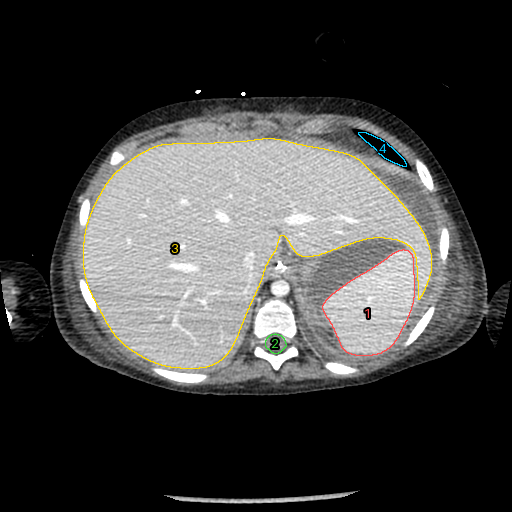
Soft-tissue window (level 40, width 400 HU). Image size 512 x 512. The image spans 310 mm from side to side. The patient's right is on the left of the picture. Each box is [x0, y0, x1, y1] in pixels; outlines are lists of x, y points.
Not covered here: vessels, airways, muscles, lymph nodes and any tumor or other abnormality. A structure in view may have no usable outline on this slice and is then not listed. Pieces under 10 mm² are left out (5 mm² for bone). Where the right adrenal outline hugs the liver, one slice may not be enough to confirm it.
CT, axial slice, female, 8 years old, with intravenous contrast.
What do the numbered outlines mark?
1: spleen
2: spinal canal
3: liver
4: left lung
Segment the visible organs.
| Organ or tissue | Where |
|---|---|
| Liver | outline 262,138 334,150 359,159 398,198 425,235 431,253 431,272 422,295 418,299 415,254 401,241 367,238 319,255 301,256 281,235 238,335 221,360 206,367 180,368 142,357 111,331 86,282 84,234 98,196 117,170 154,146; 175.3 cm² |
| Spinal canal | [265, 333, 286, 353] |
| Esophagus | [267, 259, 291, 277]; 1.3 cm² |
| Stomach | [290, 259, 319, 279]; 1.5 cm² |
| Spleen | outline 402,249 408,250 413,257 414,297 398,337 381,353 355,355 346,352 322,309 323,303 347,282; 24.0 cm² |
| Left lung | outline 358,132 366,132 386,142 404,159 406,166 399,165 384,158 366,142 358,134; 2.2 cm² |
| Bones | [6, 310, 11, 322]; [80, 200, 90, 225]; [80, 280, 96, 311]; [111, 152, 123, 164]; outline 156,368 181,373 202,374 205,377 198,382 179,382 159,374 155,371; [254, 300, 295, 337]; outline 257,347 261,348 268,354 272,354 275,356 284,353 289,348 294,347 297,350 297,354 295,356 285,359 279,367 275,369 266,359 259,357 254,353; [326, 362, 355, 374]; outline 431,307 434,309 433,313 423,330 412,342 406,344 412,330 423,315; [416, 161, 433, 189]; [439, 228, 448, 259] |
| Skin surface | outline 235,96 351,98 378,106 404,122 427,146 447,176 475,238 487,280 494,288 508,294 498,328 493,332 475,334 441,357 369,383 283,395 210,395 175,391 139,381 88,360 52,327 28,340 18,338 10,326 1,299 0,264 2,261 18,261 41,270 47,267 70,198 105,144 126,124 156,108 198,98 |